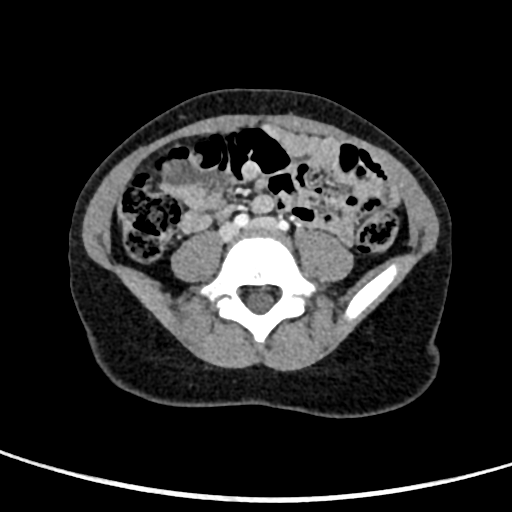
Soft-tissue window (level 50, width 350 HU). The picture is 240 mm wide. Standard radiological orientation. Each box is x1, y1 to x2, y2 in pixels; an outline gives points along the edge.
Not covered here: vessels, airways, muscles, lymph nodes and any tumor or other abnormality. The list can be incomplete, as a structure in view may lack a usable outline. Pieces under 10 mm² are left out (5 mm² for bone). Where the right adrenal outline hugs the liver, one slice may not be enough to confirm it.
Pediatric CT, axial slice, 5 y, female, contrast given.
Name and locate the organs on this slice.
Large intestine: outline [205, 141, 215, 142, 219, 147, 221, 158, 216, 165, 202, 169, 193, 160, 185, 159, 164, 167, 157, 174, 155, 187, 177, 197, 183, 206, 183, 214, 167, 247, 157, 259, 149, 263, 135, 261, 126, 253, 121, 242, 117, 215, 120, 193, 133, 174, 164, 148]; x1=355 y1=208 x2=398 y2=256; 16.4 cm². Small intestine at outline [258, 123, 359, 144, 372, 153, 388, 173, 399, 195, 399, 205, 377, 207, 365, 215, 358, 222, 349, 247, 331, 233, 301, 223, 290, 213, 278, 210, 255, 212, 251, 207, 253, 189, 236, 184, 225, 192, 225, 198, 232, 206, 228, 217, 195, 233, 183, 232, 185, 204, 179, 195, 158, 187, 161, 174, 187, 161, 200, 172, 216, 168, 223, 160, 222, 148, 215, 138, 202, 137]; 37.2 cm². Bones: outline [251, 238, 278, 241, 293, 258, 301, 276, 314, 288, 307, 295, 293, 295, 303, 301, 303, 311, 297, 316, 280, 320, 263, 341, 257, 341, 239, 322, 220, 315, 217, 304, 224, 298, 230, 299, 232, 297, 229, 294, 222, 293, 211, 299, 202, 292, 219, 275, 229, 251, 241, 240] with a hole [265, 283, 278, 285, 283, 294, 268, 312, 256, 315, 240, 301, 235, 291, 243, 284]; outline [392, 265, 395, 267, 395, 274, 392, 280, 355, 317, 350, 318, 347, 315, 346, 311, 355, 295, 368, 283]. The skin surface is at outline [229, 88, 286, 89, 334, 101, 363, 117, 402, 146, 440, 191, 451, 222, 451, 272, 439, 329, 437, 372, 430, 386, 412, 402, 393, 411, 358, 418, 326, 418, 263, 406, 168, 406, 128, 393, 111, 382, 98, 367, 80, 323, 69, 282, 68, 237, 76, 201, 103, 160, 141, 126, 184, 100].